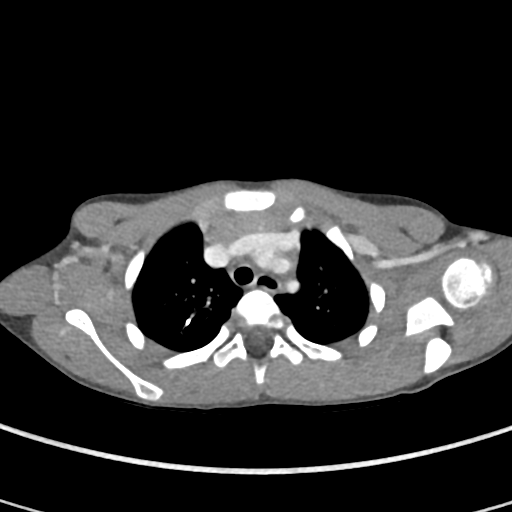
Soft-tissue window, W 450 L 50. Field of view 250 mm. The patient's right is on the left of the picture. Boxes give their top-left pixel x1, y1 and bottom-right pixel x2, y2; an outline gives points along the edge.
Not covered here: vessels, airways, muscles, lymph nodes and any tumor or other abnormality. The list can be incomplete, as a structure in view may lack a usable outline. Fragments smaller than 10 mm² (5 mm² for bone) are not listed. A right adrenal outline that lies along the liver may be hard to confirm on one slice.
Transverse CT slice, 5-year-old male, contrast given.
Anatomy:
Right lung: outline [186, 224, 193, 225, 200, 234, 204, 262, 213, 270, 223, 270, 241, 295, 209, 341, 200, 347, 180, 351, 149, 337, 140, 328, 132, 297, 144, 263, 154, 247, 166, 235] with a hole [208, 294, 212, 296, 211, 312, 200, 308] with a hole [194, 307, 199, 312, 180, 334, 184, 320]; area 20.4 cm²
Thymus: x1=210 y1=212 x2=283 y2=244; area 3.8 cm²
Vertebral canal: x1=245 y1=327 x2=273 y2=356
Esophagus: x1=253 y1=273 x2=279 y2=293
Left lung: outline [313, 231, 322, 234, 343, 253, 361, 279, 367, 295, 367, 313, 362, 325, 349, 335, 326, 343, 306, 338, 275, 299, 284, 294, 297, 294, 301, 290, 298, 268, 302, 235]; area 15.2 cm²
Bone: outline [73, 309, 80, 309, 88, 316, 99, 340, 116, 360, 133, 374, 142, 380, 158, 387, 162, 391, 159, 397, 156, 399, 145, 398, 137, 394, 130, 379, 105, 355, 91, 337, 83, 330, 67, 321, 65, 315, 68, 311]; x1=125 y1=252 x2=143 y2=288; x1=126 y1=323 x2=143 y2=348; outline [223, 326, 225, 326, 228, 330, 227, 337, 222, 343, 214, 349, 204, 361, 200, 361, 179, 368, 168, 368, 164, 364, 166, 360, 178, 354, 191, 352, 207, 345, 218, 335]; outline [237, 334, 241, 336, 243, 346, 246, 352, 245, 358, 243, 359, 236, 356, 222, 367, 218, 366, 214, 362, 214, 355, 228, 344]; x1=225 y1=191 x2=275 y2=211; x1=236 y1=290 x2=282 y2=327; x1=255 y1=366 x2=265 y2=383; outline [277, 335, 292, 349, 301, 354, 302, 358, 299, 363, 294, 364, 282, 353, 278, 354, 275, 357, 272, 357, 270, 355, 270, 351, 274, 345, 274, 339]; outline [289, 326, 292, 326, 294, 330, 305, 340, 335, 350, 340, 354, 339, 358, 335, 360, 311, 358, 288, 337, 287, 329]; x1=290 y1=207 x2=303 y2=222; x1=326 y1=226 x2=353 y2=258; x1=359 y1=325 x2=376 y2=346; x1=370 y1=283 x2=384 y2=311; x1=406 y1=297 x2=453 y2=335; x1=424 y1=338 x2=451 y2=372; x1=442 y1=258 x2=490 y2=307
Body surface (skin): outline [274, 178, 299, 178, 360, 193, 405, 196, 429, 205, 459, 224, 509, 234, 510, 348, 419, 391, 375, 401, 321, 407, 266, 404, 239, 409, 228, 406, 198, 409, 151, 405, 92, 389, 65, 375, 1, 329, 1, 276, 56, 244, 76, 210, 86, 201, 105, 194, 160, 192, 215, 180, 260, 181]